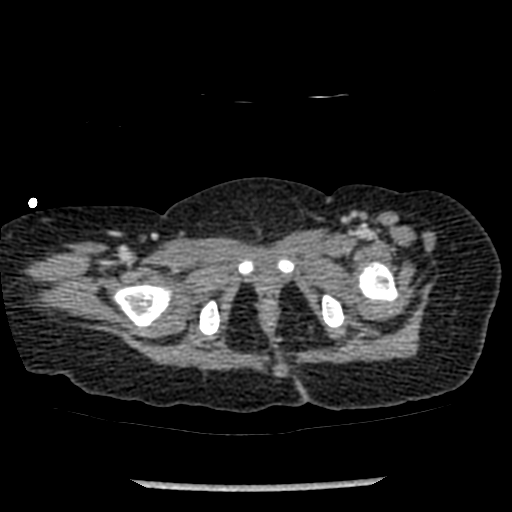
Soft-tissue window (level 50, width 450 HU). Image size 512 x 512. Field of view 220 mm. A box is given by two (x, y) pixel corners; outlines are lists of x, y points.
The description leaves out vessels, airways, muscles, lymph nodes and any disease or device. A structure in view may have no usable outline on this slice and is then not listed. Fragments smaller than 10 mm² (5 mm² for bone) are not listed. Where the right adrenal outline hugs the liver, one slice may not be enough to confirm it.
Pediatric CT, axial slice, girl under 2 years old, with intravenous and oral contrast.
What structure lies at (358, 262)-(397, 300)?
Left proximal femur.
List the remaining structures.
- Right proximal femur: (114, 284)-(169, 327)
- Other bones: (199, 301)-(219, 334); (239, 261)-(252, 273); (278, 259)-(293, 272); (322, 295)-(344, 327)
- Outer skin contour: outline (256, 177) (289, 180) (319, 189) (372, 185) (395, 190) (430, 190) (462, 204) (489, 236) (499, 259) (501, 274) (483, 347) (468, 377) (442, 395) (387, 408) (333, 410) (286, 406) (254, 412) (230, 412) (194, 406) (155, 406) (105, 397) (90, 393) (63, 378) (40, 373) (25, 362) (1, 303) (4, 299) (0, 271) (1, 226) (39, 207) (123, 205) (159, 209) (217, 184)